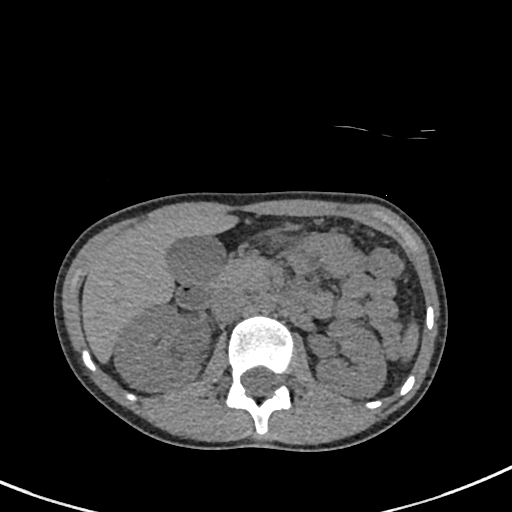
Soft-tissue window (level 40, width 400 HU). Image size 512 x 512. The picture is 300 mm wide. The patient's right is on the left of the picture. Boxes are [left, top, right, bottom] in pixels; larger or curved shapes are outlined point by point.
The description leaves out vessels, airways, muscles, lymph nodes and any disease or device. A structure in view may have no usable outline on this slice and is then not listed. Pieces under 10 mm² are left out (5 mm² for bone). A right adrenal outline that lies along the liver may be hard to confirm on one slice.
Axial CT, 14 y, female.
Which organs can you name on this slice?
Spinal canal, liver, gallbladder, spleen, stomach, pancreas, duodenum, small intestine, large intestine, right kidney and left kidney.
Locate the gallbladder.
Outline 206,234 214,236 225,248 225,257 221,269 202,281 190,283 178,282 171,275 165,262 165,253 168,245 181,237.
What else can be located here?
Spinal canal: outline 253,366 267,366 271,368 275,373 277,378 277,385 273,392 269,395 253,395 249,393 244,387 244,374 248,369
Liver: outline 216,215 237,215 239,220 223,231 181,235 165,245 162,261 174,285 169,300 134,315 117,336 107,362 102,363 91,350 82,323 84,285 102,248 127,228 146,219
Spleen: outline 413,321 418,326 418,342 410,358 407,361 403,362 401,360 402,339 409,324
Stomach: outline 279,233 288,234 291,237 290,243 282,248 270,249 268,247 267,240 271,236
Pancreas: outline 242,257 266,258 278,264 283,272 283,285 281,289 277,292 264,292 218,287 214,281 219,273 231,261
Duodenum: outline 208,280 211,280 215,287 215,290 206,308 199,310 191,310 182,308 176,303 174,294 177,287 180,285 195,284; outline 293,277 302,278 308,281 316,290 314,297 305,304 299,304 295,302 289,298 283,291 286,282
Small intestine: outline 310,230 336,231 350,236 355,246 367,256 365,273 372,279 395,282 397,292 392,300 399,309 394,321 379,332 364,316 345,320 333,316 316,317 304,311 321,289 331,290 337,299 342,294 339,282 327,271 317,269 306,275 298,275 280,254 293,243 296,235
Large intestine: outline 378,247 383,247 393,251 405,263 405,267 396,279 376,276 368,269 367,265 369,255; outline 393,322 399,322 402,325 399,337 400,353 399,358 397,360 389,361 382,343 382,334 384,330
Right kidney: outline 164,305 192,314 208,324 213,332 211,349 199,373 188,385 167,392 144,391 125,381 114,364 113,353 123,330 138,314
Left kidney: outline 333,321 359,324 368,329 380,343 385,356 386,377 383,386 374,395 366,398 344,395 329,389 317,379 316,367 321,359 338,359 348,364 352,362 352,359 335,344 327,332 329,324
Skeleton: [83, 351, 95, 369]; outline 257,316 278,322 287,330 292,342 289,361 281,372 275,372 265,365 258,364 239,376 244,394 258,407 273,397 276,390 282,386 288,392 289,407 275,409 270,413 267,430 264,433 257,431 256,423 246,409 230,407 227,404 233,383 233,368 229,359 233,331 243,321; [367, 401, 380, 408]; [401, 376, 414, 394]; [427, 307, 433, 328]
Outer skin contour: outline 291,190 352,192 382,198 410,217 431,244 445,289 447,331 435,374 413,408 386,430 355,445 327,451 290,451 261,447 196,449 173,445 139,431 104,406 70,367 60,345 54,319 56,279 77,238 91,225 118,210 162,196 190,192